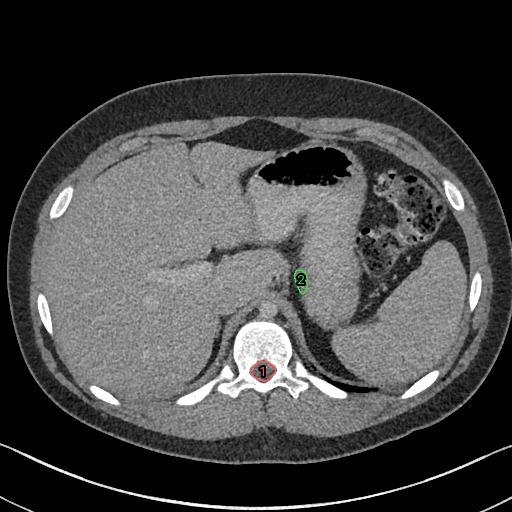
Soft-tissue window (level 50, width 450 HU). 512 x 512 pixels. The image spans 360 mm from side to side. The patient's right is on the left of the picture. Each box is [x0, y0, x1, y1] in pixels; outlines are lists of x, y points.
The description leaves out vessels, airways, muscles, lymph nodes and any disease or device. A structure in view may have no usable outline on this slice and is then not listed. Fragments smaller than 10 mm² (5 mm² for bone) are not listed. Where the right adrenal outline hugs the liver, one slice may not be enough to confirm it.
Axial CT image, male, 13 years old, contrast given.
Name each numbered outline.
1: spinal canal
2: pancreas
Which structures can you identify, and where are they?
- Spinal canal: outline 260,361 266,361 275,368 275,372 267,380 264,381 255,378 250,373 250,369
- Left lung: [343, 386, 355, 389]
- Liver: outline 205,141 275,152 239,176 247,206 249,233 233,247 214,245 206,256 148,268 144,271 144,280 184,292 211,275 220,259 261,247 273,248 280,253 283,271 273,275 267,287 244,306 218,317 213,327 210,355 191,381 162,396 125,399 104,387 84,381 62,352 43,279 48,245 54,229 75,197 109,168 166,144 182,142 189,153 196,144
- Spleen: outline 442,240 455,248 465,265 467,278 461,322 452,346 434,367 410,381 386,385 358,377 337,356 331,344 332,337 348,326 373,323 387,298 422,265 424,254
- Stomach: outline 313,143 347,148 360,162 367,179 365,205 354,237 354,251 360,267 361,299 350,319 334,331 311,320 302,306 309,277 296,265 300,224 282,244 269,246 244,242 251,232 246,196 249,178 273,158
- Pancreas: outline 296,270 302,270 307,276 307,286 304,293 301,293 296,285 294,278 294,273
- Large intestine: outline 386,168 397,174 412,171 426,179 445,200 447,213 432,238 410,245 389,276 379,283 373,283 356,252 356,239 359,229 368,224 380,222 390,228 399,224 396,207 372,192 377,176
- Right adrenal gland: [214, 321, 221, 338]
- Bones: outline 39,295 42,295 47,303 51,319 51,332 48,331 44,325 38,311 37,300; outline 68,187 70,187 72,191 71,198 67,207 60,215 56,217 51,217 50,211 56,199 60,193; outline 91,386 96,386 106,391 115,398 118,403 112,404 100,399 92,392 90,389; outline 225,366 228,366 232,373 230,379 224,377 215,382 209,392 199,401 193,404 182,405 177,402 181,397 199,389 213,380 216,380 220,376; outline 263,321 280,327 289,340 291,355 287,368 293,378 307,384 307,387 297,394 297,397 294,397 287,387 281,385 264,392 252,387 244,388 234,397 218,390 220,384 229,383 240,374 234,359 234,344 239,331 251,322 with a hole 264,357 277,368 277,371 267,382 262,383 249,374 249,369 258,358; outline 297,362 301,364 309,375 323,380 344,392 346,395 345,397 332,397 324,393 307,377 298,376 296,374; outline 433,371 437,371 438,374 431,384 416,394 409,397 402,397 417,381; outline 445,181 453,185 461,195 463,200 462,209 456,209 450,203 446,195 444,183; outline 477,273 479,274 479,277 481,279 481,289 477,302 472,309 470,307 469,301 470,288 472,280
- Skin surface: outline 262,72 328,74 387,86 428,107 459,135 487,174 510,227 510,330 488,374 461,406 431,425 366,451 317,463 213,463 150,451 76,419 44,392 30,372 16,337 6,281 8,241 14,212 30,176 48,149 68,128 104,102 135,88 168,80